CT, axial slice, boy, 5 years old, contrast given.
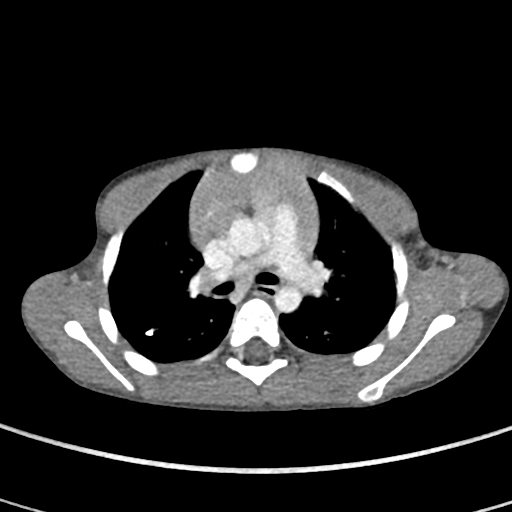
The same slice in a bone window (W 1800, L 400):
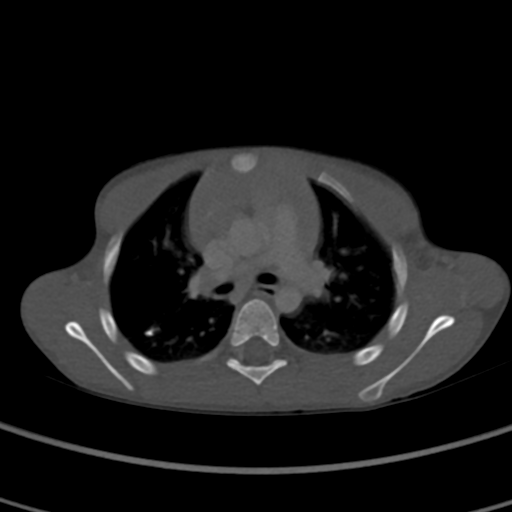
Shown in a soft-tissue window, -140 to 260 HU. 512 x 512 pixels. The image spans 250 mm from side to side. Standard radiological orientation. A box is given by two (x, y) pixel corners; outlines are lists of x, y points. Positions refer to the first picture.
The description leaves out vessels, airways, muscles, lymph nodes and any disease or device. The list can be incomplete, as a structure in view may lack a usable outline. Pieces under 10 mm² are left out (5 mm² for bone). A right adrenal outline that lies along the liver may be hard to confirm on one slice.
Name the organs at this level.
Spinal canal, right lung, left lung, thymus and esophagus.
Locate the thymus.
Outline (263, 157) (280, 158) (303, 172) (318, 219) (312, 252) (309, 254) (302, 245) (298, 234) (298, 210) (288, 199) (241, 208) (234, 214) (224, 235) (212, 237) (199, 249) (190, 232) (189, 208) (192, 196) (208, 169) (213, 164) (223, 163) (244, 174).
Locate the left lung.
Outline (313, 184) (329, 190) (365, 222) (391, 258) (395, 291) (391, 312) (367, 343) (351, 351) (310, 351) (297, 345) (280, 324) (281, 316) (296, 315) (306, 302) (327, 301) (330, 298) (327, 285) (337, 273) (318, 255) (322, 216).
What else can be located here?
- Spinal canal: outline (254, 337) (262, 339) (269, 349) (269, 358) (264, 363) (251, 363) (244, 357) (244, 346) (249, 340)
- Right lung: outline (191, 174) (197, 174) (197, 180) (185, 207) (183, 234) (186, 247) (200, 256) (201, 263) (189, 276) (184, 291) (192, 300) (200, 297) (224, 300) (233, 307) (233, 311) (225, 334) (212, 349) (195, 357) (158, 361) (139, 351) (118, 327) (110, 301) (110, 280) (122, 242) (131, 226) (164, 191) with a hole (152, 325) (160, 329) (152, 336) (146, 336) (143, 333); (216, 284)-(232, 293)
- Esophagus: (251, 284)-(277, 299)
- Skeleton: outline (73, 320) (81, 326) (90, 341) (110, 364) (130, 383) (133, 389) (128, 389) (83, 342) (73, 338) (66, 332) (64, 329) (65, 324); (99, 308)-(116, 342); outline (120, 233) (121, 237) (117, 254) (111, 271) (105, 282) (102, 268) (105, 252) (111, 239); outline (127, 351) (139, 354) (150, 361) (154, 365) (156, 373) (148, 375) (133, 368) (125, 358) (125, 352); (199, 352)-(215, 362); outline (230, 358) (236, 359) (244, 366) (266, 366) (275, 359) (285, 360) (287, 363) (284, 366) (272, 372) (261, 383) (256, 384) (238, 371) (229, 367) (226, 364) (226, 362); outline (255, 298) (264, 301) (275, 316) (278, 344) (276, 346) (272, 346) (259, 335) (253, 335) (242, 344) (233, 346) (230, 342) (232, 332) (234, 330) (233, 324) (235, 317) (245, 303); (231, 154)-(256, 172); outline (323, 172) (340, 183) (349, 193) (352, 200) (351, 201) (345, 197) (331, 185) (318, 180) (318, 177); outline (378, 343) (383, 345) (383, 349) (373, 361) (364, 365) (357, 365) (354, 363) (353, 356) (358, 351); outline (442, 314) (452, 316) (455, 319) (453, 324) (432, 336) (419, 351) (386, 382) (382, 389) (382, 393) (378, 398) (370, 400) (361, 399) (358, 393) (367, 386) (388, 374) (405, 360) (423, 339) (432, 321); outline (405, 301) (408, 304) (408, 309) (404, 323) (401, 329) (393, 337) (390, 338) (388, 331) (388, 324) (390, 319) (396, 308); outline (394, 246) (401, 251) (407, 265) (407, 278) (401, 295) (399, 295) (398, 293) (398, 277) (394, 268) (394, 258) (392, 252)
- Outer skin contour: outline (236, 146) (297, 148) (352, 160) (385, 174) (409, 195) (425, 233) (433, 242) (443, 248) (487, 258) (510, 276) (510, 305) (483, 344) (456, 371) (416, 393) (372, 405) (291, 411) (177, 407) (102, 393) (68, 378) (44, 354) (26, 328) (22, 302) (27, 290) (39, 278) (73, 264) (88, 251) (97, 227) (98, 200) (113, 178) (133, 166) (164, 156)